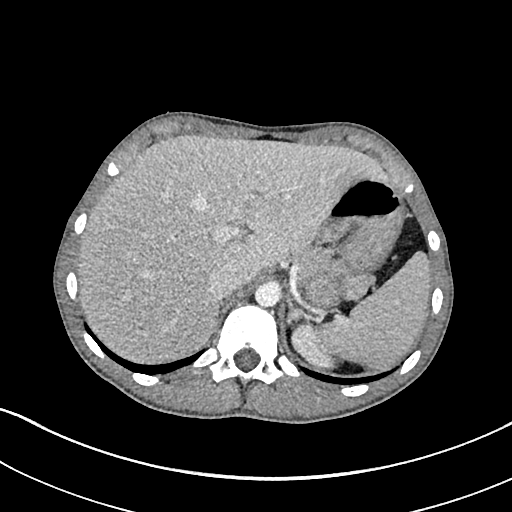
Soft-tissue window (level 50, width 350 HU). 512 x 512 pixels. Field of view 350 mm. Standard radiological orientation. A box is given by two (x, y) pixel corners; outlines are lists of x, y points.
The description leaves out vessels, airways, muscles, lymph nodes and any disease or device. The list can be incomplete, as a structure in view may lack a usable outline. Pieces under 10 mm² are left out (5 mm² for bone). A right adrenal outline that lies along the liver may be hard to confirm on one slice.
Pediatric CT, axial slice, male aged 16, with contrast.
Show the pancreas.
Outline (310, 244) (331, 248) (345, 263) (364, 272) (374, 274) (376, 277) (375, 284) (367, 289) (362, 298) (352, 302) (341, 300) (341, 285) (339, 281) (327, 274) (313, 275) (298, 288) (297, 275) (299, 263) (305, 249); area 10.8 cm².
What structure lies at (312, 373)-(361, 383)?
Left lung.
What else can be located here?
- Liver: outline (176, 135) (352, 148) (375, 160) (390, 180) (361, 176) (351, 181) (331, 203) (310, 242) (263, 269) (248, 283) (221, 299) (215, 329) (196, 351) (164, 363) (137, 363) (108, 348) (87, 322) (78, 291) (78, 250) (90, 214) (108, 184) (144, 149); area 196.2 cm²
- Right lung: outline (114, 356) (126, 362) (130, 362) (132, 364) (139, 364) (142, 366) (159, 366) (163, 364) (171, 364) (173, 362) (177, 362) (179, 360) (191, 357) (193, 359) (183, 365) (163, 373) (141, 373) (139, 371) (133, 371) (124, 366) (120, 362) (118, 362) (114, 358); area 2.6 cm²
- Vertebral canal: outline (245, 348) (249, 348) (255, 351) (258, 354) (259, 358) (257, 365) (250, 370) (240, 369) (235, 364) (234, 361) (235, 354) (239, 350)
- Left adrenal: outline (287, 297) (296, 309) (298, 308) (312, 317) (324, 318) (320, 322) (303, 319) (289, 327) (286, 322); area 2.1 cm²
- Left kidney: outline (301, 323) (311, 324) (315, 328) (315, 334) (321, 345) (330, 355) (338, 360) (339, 362) (335, 367) (321, 368) (313, 365) (304, 359) (296, 351) (291, 342) (291, 333) (293, 329); area 5.7 cm²
- Stomach: outline (316, 276) (328, 276) (333, 278) (339, 284) (339, 300) (336, 305) (330, 309) (315, 309) (311, 307) (301, 296) (301, 292) (305, 284) (310, 279); outline (362, 178) (386, 182) (398, 193) (405, 206) (403, 224) (391, 250) (380, 262) (368, 268) (351, 264) (337, 252) (333, 243) (326, 243) (319, 238) (322, 224) (337, 198) (349, 185); area 30.7 cm²
- Spleen: outline (418, 251) (427, 258) (429, 295) (419, 333) (410, 348) (389, 365) (375, 370) (332, 354) (320, 341) (316, 328) (348, 318) (354, 307) (381, 287); area 33.4 cm²
- Bone: outline (70, 273) (72, 273) (76, 279) (76, 291) (74, 297) (72, 298) (66, 286) (66, 279); (74, 214)-(86, 233); (84, 334)-(103, 357); (108, 163)-(118, 175); outline (135, 373) (155, 377) (157, 378) (157, 381) (151, 385) (142, 385) (134, 379) (133, 375); outline (211, 348) (215, 350) (216, 358) (206, 365) (195, 366) (194, 363) (206, 351); outline (245, 306) (254, 306) (259, 310) (264, 310) (275, 322) (277, 341) (273, 364) (282, 374) (269, 383) (252, 376) (245, 378) (239, 374) (216, 381) (210, 369) (221, 358) (217, 345) (226, 319) (234, 310) with a hole (246, 341) (250, 343) (261, 359) (255, 368) (244, 373) (235, 366) (233, 354) (243, 347); outline (282, 356) (284, 356) (295, 367) (299, 374) (297, 376) (289, 375) (283, 370) (279, 362) (279, 359); outline (358, 385) (366, 385) (368, 388) (363, 393) (356, 396) (345, 395) (342, 392) (342, 389) (346, 387); outline (416, 351) (419, 351) (420, 353) (416, 363) (409, 370) (404, 373) (401, 373) (404, 362); (428, 231)-(439, 250); outline (437, 288) (442, 293) (442, 301) (440, 308) (436, 313) (434, 312) (432, 307) (432, 295)
- Body surface (skin): outline (170, 112) (192, 112) (258, 126) (349, 122) (374, 130) (402, 154) (419, 178) (443, 231) (453, 284) (451, 312) (443, 338) (433, 358) (417, 378) (376, 405) (334, 419) (309, 423) (282, 423) (251, 417) (203, 419) (148, 407) (106, 381) (84, 361) (66, 331) (54, 292) (54, 265) (64, 230) (110, 152) (142, 123)